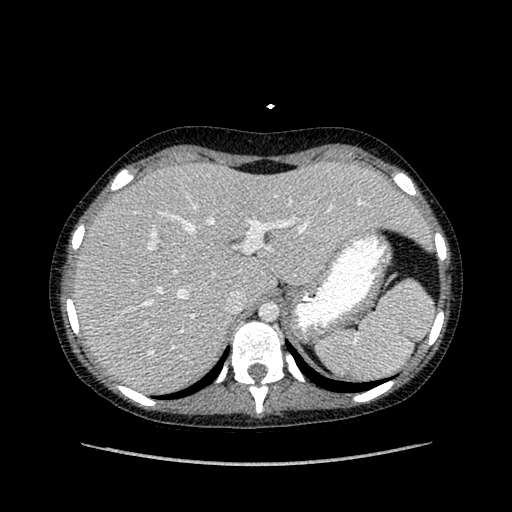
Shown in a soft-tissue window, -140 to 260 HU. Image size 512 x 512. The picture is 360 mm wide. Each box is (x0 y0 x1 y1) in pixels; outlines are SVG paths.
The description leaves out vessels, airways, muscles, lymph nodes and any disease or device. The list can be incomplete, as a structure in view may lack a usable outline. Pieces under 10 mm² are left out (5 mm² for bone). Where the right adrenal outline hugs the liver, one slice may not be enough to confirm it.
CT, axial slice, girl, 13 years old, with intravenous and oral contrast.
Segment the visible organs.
- Liver: outline M188 162L214 163L256 175L284 172L315 163L361 166L387 180L414 206L427 227L432 251L391 229L378 226L358 228L338 244L311 279L295 285L280 283L253 307L236 316L215 361L195 381L164 393L138 391L109 375L86 341L75 298L77 263L94 220L115 196L155 170Z
- Vertebral canal: (248 363 266 380)
- Stomach: outline M369 228L379 230L391 249V259L377 299L363 315L319 340L311 343L300 341L288 324L285 287L302 286L313 280L349 238Z
- Left lung: outline M296 355L307 366L318 375L324 378L337 382H346L352 384L370 383L371 386L367 389H363L360 391H333L331 389L322 387L307 376L298 366L295 357Z
- Spleen: outline M406 278L418 283L434 305L431 325L415 342L406 362L389 374L365 380L342 377L326 367L316 354V344L335 332L354 329L376 308L387 291Z
- Bone: (66 299 78 333); (71 225 84 248); outline M123 170H126L133 177L120 188L113 190L111 188L112 183L116 176Z; outline M118 386H124L132 389L153 401L154 404L151 406L141 404L122 393Z; (217 367 226 382); outline M250 322L268 325L280 340L279 349L282 358L281 370L283 376L276 381L264 384L267 387V391L260 412L256 411L255 400L249 389L251 386L259 388L263 385L261 381L267 373V366L259 362L250 364L247 367V372L254 382L247 384L239 382L235 378L236 373L232 365L235 333L241 325Z; outline M288 355L292 357L295 365L303 378L302 381L295 377L289 370V364L286 360V356Z; outline M386 382H392V384L383 393L366 401L360 402L354 399L355 396L365 393Z; outline M398 173L404 174L411 181L415 190L414 194H409L404 191L396 183L394 177Z; outline M440 312H442L443 314L442 326L435 341L430 344L428 342L430 330L436 316Z; (435 233 446 259)
- Body surface (skin): outline M182 126H215L248 132H281L320 126L351 128L388 145L417 173L451 224L461 257L463 287L451 341L434 371L410 397L380 411L326 423L262 429L185 427L157 423L128 413L102 398L80 379L60 345L50 311V268L60 232L83 196L123 154L154 134Z